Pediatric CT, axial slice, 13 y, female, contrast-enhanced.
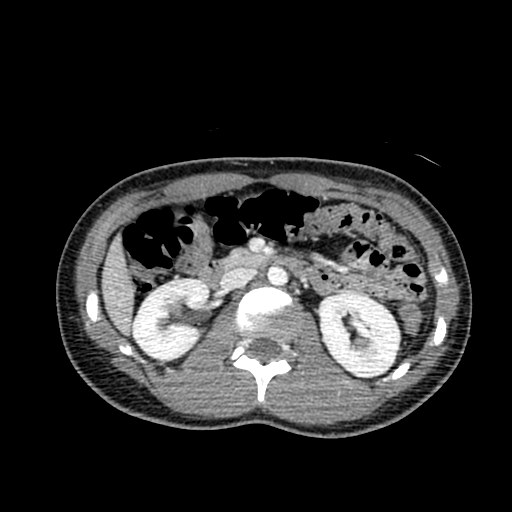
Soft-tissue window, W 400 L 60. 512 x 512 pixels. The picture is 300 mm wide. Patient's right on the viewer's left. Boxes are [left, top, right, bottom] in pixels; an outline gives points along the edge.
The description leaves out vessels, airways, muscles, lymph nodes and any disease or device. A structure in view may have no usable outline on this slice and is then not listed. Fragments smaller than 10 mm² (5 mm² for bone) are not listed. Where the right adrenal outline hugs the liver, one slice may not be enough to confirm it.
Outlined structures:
| Organ or tissue | Where |
|---|---|
| Liver | [102, 232, 133, 336]; 7.3 cm² |
| Large intestine | outline 186,201 195,205 196,213 192,216 183,209 176,209 173,225 190,227 193,231 193,241 176,256 168,275 159,273 155,277 158,285 145,295 137,296 122,246 122,228 150,208; outline 272,187 316,196 322,206 352,202 380,213 410,242 421,263 416,260 393,261 372,239 353,232 318,235 291,243 278,242 259,234 251,235 247,243 237,246 222,246 214,241 211,225 216,218 203,210 204,198 210,195 238,197; [394, 301, 422, 335]; 46.2 cm² |
| Right kidney | outline 176,279 200,280 208,287 209,296 200,303 187,299 175,302 169,308 166,317 157,319 156,327 161,332 167,332 181,325 205,326 206,329 196,343 181,357 158,360 147,355 137,344 132,334 132,324 144,299 159,286; 13.0 cm² |
| Small intestine | outline 178,210 181,210 189,217 194,217 199,211 209,228 209,235 214,243 212,257 199,266 194,275 182,273 174,268 174,263 178,256 186,247 192,245 195,239 194,229 191,225 186,223 175,225 177,218 176,212; outline 356,239 372,244 393,263 418,263 425,272 427,299 419,304 403,299 387,301 348,291 320,296 305,275 298,277 294,274 298,259 323,264 340,274 349,273 352,268 340,262 338,257; 22.0 cm² |
| Duodenum | [198, 259, 223, 289]; [272, 254, 295, 272]; 2.7 cm² |
| Pancreas | outline 238,247 247,248 250,252 268,256 270,259 268,262 259,268 241,266 234,267 224,272 225,268 222,262 222,258 226,257 231,250; 2.6 cm² |
| Spinal canal | [250, 337, 279, 362] |
| Left kidney | outline 344,293 361,295 379,303 389,311 399,327 400,341 395,359 391,367 381,375 362,378 351,374 338,363 322,340 318,305 328,296; 18.5 cm² |
| Bones | [86, 293, 98, 321]; [120, 345, 132, 354]; outline 238,347 240,347 243,350 243,355 249,358 256,359 263,366 267,365 271,361 278,361 284,359 290,367 285,373 276,374 270,379 265,389 263,401 259,401 257,398 257,384 253,374 245,369 238,368 233,364 235,360 231,357 235,349; [236, 287, 300, 336]; [391, 363, 409, 379]; [433, 317, 446, 344]; [435, 268, 447, 283] |
| Skin surface | outline 222,156 307,156 368,164 407,181 441,213 457,238 467,265 472,295 471,325 465,350 455,370 422,405 386,427 343,437 313,436 258,422 229,428 176,428 145,421 118,410 82,380 64,350 56,316 58,261 76,221 94,199 131,174 172,162 |